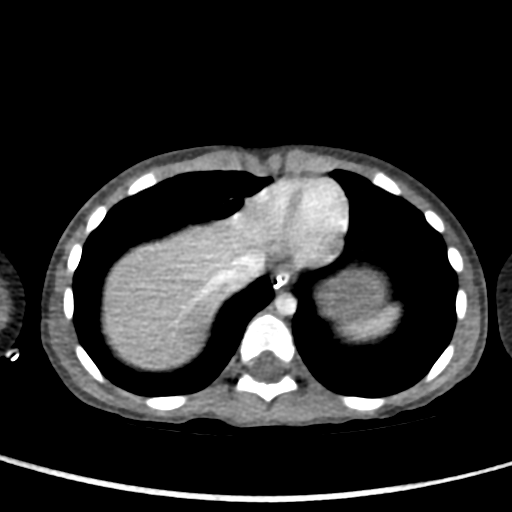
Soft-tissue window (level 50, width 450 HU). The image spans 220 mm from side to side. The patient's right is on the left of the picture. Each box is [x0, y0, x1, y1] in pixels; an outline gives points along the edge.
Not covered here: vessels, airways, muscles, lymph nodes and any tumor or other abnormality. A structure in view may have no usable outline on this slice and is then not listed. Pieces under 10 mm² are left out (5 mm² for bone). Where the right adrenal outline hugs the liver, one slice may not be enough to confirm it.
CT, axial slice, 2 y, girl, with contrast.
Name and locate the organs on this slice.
- Right lung: outline 191,172 246,172 268,181 250,195 244,195 233,212 223,217 183,221 167,231 147,235 128,245 111,260 101,274 95,325 107,355 129,374 142,378 152,380 180,376 181,370 190,369 202,357 212,341 222,310 230,301 239,298 261,278 269,282 272,296 250,317 235,350 204,387 173,395 141,395 109,379 80,342 74,324 74,273 88,237 116,205 165,180; 27.3 cm²
- Liver: outline 245,206 250,206 273,226 288,247 289,255 253,265 224,286 205,341 187,362 170,369 144,370 118,358 109,347 101,324 104,285 114,264 138,246 161,240 190,226 227,219; 31.6 cm²
- Spinal canal: outline 264,352 272,354 277,359 280,367 280,374 273,380 267,382 257,380 252,374 252,366 256,357
- Heart: outline 298,177 329,178 345,198 347,223 339,245 333,252 304,254 294,251 274,224 254,206 256,195 269,185 282,179; 10.1 cm²
- Esophagus: [272, 271, 289, 289]
- Stomach: outline 356,258 378,261 384,265 392,285 389,297 382,307 362,320 352,323 328,322 322,317 318,307 316,287 342,262; 7.1 cm²
- Spleen: outline 394,303 397,304 400,308 399,316 391,330 383,335 368,340 357,341 343,336 336,329 338,326 359,324; 2.2 cm²
- Bones: [64, 288, 73, 318]; [68, 244, 81, 271]; [76, 346, 102, 381]; [86, 206, 105, 231]; [128, 173, 155, 193]; [146, 396, 185, 410]; outline 244,375 248,375 253,380 265,384 277,383 287,376 295,383 296,386 292,390 279,393 269,400 266,400 256,393 239,390 237,388 239,380; outline 266,314 278,319 289,333 293,347 293,354 288,361 281,359 270,349 262,350 247,361 242,359 241,347 249,326 257,318; [343, 397, 383, 410]; [374, 173, 400, 193]; [425, 211, 443, 231]; [427, 346, 453, 380]; [448, 248, 462, 271]; [456, 290, 466, 318]
- Skin surface: outline 290,144 341,148 378,158 399,168 445,205 488,269 494,270 510,259 510,351 499,344 491,344 467,376 419,407 386,417 310,427 238,427 205,420 163,423 104,411 84,402 65,385 32,326 23,333 10,353 1,356 1,254 13,264 33,292 40,285 60,238 77,213 102,187 128,168 154,156 189,148